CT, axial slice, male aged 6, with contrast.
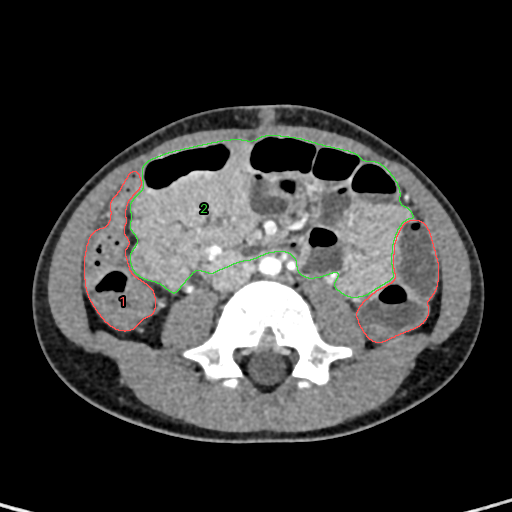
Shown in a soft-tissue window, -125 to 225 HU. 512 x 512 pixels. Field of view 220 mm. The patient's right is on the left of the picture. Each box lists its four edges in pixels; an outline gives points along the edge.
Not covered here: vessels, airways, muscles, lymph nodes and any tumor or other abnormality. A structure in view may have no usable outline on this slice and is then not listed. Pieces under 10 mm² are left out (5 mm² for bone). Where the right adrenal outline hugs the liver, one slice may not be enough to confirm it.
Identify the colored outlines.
1: large bowel
2: small bowel
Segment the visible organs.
Small bowel: outline (265, 135) (301, 138) (348, 150) (363, 160) (380, 163) (390, 172) (399, 187) (401, 204) (411, 211) (413, 217) (404, 221) (395, 235) (391, 254) (393, 277) (389, 281) (366, 295) (350, 297) (335, 288) (336, 272) (305, 277) (298, 272) (295, 259) (284, 251) (269, 252) (213, 273) (196, 270) (174, 293) (134, 272) (130, 253) (137, 239) (130, 229) (130, 203) (143, 187) (143, 165) (152, 158) (175, 150) (230, 139) (251, 141)
Large bowel: outline (132, 171) (139, 174) (141, 185) (128, 201) (125, 210) (124, 233) (129, 241) (125, 255) (131, 272) (153, 290) (155, 308) (133, 329) (124, 331) (105, 322) (90, 301) (85, 287) (84, 256) (90, 235) (108, 223) (110, 202); outline (409, 220) (419, 220) (429, 230) (438, 262) (437, 286) (427, 302) (428, 315) (423, 323) (385, 341) (375, 342) (363, 332) (356, 312) (365, 299) (394, 279) (394, 243) (400, 228)
Bone: outline (259, 282) (286, 286) (307, 305) (324, 343) (351, 350) (351, 355) (338, 357) (327, 365) (328, 378) (324, 383) (317, 384) (292, 374) (300, 355) (293, 346) (279, 346) (270, 325) (264, 327) (255, 346) (233, 349) (232, 359) (241, 372) (233, 387) (224, 384) (230, 377) (209, 376) (198, 361) (184, 355) (211, 338) (224, 307) (240, 289); left=299, top=382, right=307, bottom=387
Body surface (skin): outline (260, 104) (308, 106) (349, 120) (397, 150) (436, 185) (467, 229) (481, 266) (484, 304) (474, 345) (455, 375) (430, 397) (387, 421) (340, 437) (289, 443) (206, 442) (159, 433) (117, 418) (69, 388) (51, 367) (40, 346) (33, 320) (32, 288) (46, 238) (77, 191) (102, 166) (133, 143) (192, 114) (215, 108)